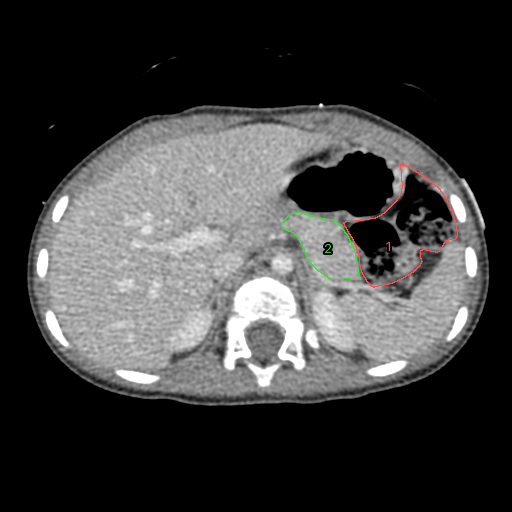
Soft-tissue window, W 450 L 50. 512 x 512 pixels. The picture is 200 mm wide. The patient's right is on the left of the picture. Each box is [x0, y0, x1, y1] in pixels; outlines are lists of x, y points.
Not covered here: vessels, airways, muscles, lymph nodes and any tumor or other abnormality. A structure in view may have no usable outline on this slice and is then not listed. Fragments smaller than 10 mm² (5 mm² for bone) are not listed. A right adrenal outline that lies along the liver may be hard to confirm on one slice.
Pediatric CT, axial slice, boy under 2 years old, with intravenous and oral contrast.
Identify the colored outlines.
1: large intestine
2: pancreas
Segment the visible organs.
Spinal canal at [246, 319, 283, 358]. Liver at outline 253,123 292,126 338,136 343,140 302,157 287,168 278,192 288,210 267,241 253,249 223,252 213,259 209,269 209,291 203,303 174,330 167,344 169,361 165,366 154,372 132,371 103,365 83,356 65,333 49,297 48,248 77,192 84,186 100,182 135,153 157,142. Spleen: outline 449,241 463,245 468,281 464,299 447,334 420,355 387,362 369,359 358,345 338,297 349,292 361,292 390,309 402,308 419,283 438,266 443,247. Stomach: outline 351,146 377,149 392,158 398,166 399,191 383,211 364,218 348,214 321,216 301,211 284,200 280,187 289,172 310,162 327,162 338,150. Pancreas at outline 293,212 336,221 347,234 354,248 360,279 330,279 318,271 308,261 298,238 281,226 283,220. Large intestine at outline 400,164 415,170 440,189 452,210 457,236 447,240 437,252 421,250 422,261 410,274 392,283 373,287 361,272 358,252 343,222 374,218 397,199 402,187. Right adrenal gland at [204, 282, 221, 315]. The left adrenal gland is at outline 302,257 305,258 311,272 326,287 316,289 310,299 308,292 307,273 301,260. The right kidney is at [169, 308, 211, 352]. Left kidney at [312, 290, 355, 351]. The bones are at [36, 249, 47, 277]; [46, 310, 68, 346]; [52, 196, 67, 222]; [116, 370, 158, 383]; outline 265,276 286,286 293,296 296,306 292,316 297,317 303,325 300,352 304,365 297,369 290,360 283,360 278,356 286,331 277,321 260,317 251,321 243,330 250,356 236,358 233,368 228,369 224,364 229,338 227,326 230,318 237,314 234,310 236,292 245,283; [248, 364, 278, 386]; [306, 330, 317, 347]; [368, 360, 406, 376]; [447, 307, 467, 340]; [450, 194, 465, 222]; [465, 247, 476, 276]. The skin surface is at outline 303,104 352,106 400,126 441,156 471,190 485,231 488,286 475,328 458,352 442,367 412,383 359,397 317,403 197,405 138,398 94,385 67,367 50,348 38,327 27,283 28,253 34,227 44,204 60,181 100,144 142,118 205,105 270,107.